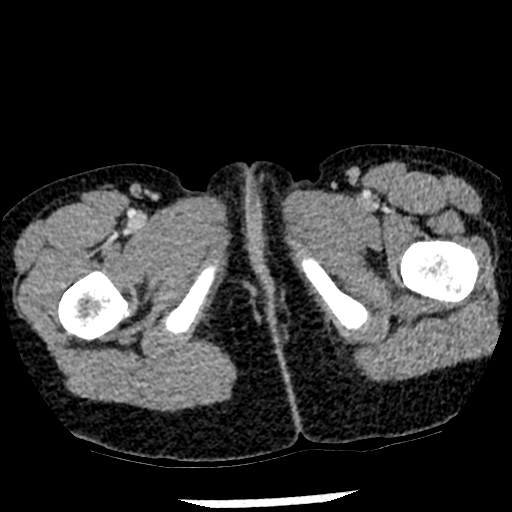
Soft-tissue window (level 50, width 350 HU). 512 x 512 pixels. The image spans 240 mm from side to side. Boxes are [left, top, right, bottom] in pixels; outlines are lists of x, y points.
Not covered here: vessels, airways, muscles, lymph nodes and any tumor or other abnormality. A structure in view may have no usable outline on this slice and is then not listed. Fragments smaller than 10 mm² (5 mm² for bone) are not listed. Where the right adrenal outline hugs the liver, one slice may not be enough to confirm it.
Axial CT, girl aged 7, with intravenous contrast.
Anatomy:
- Right proximal femur: outline 92,272 101,272 109,280 127,303 129,315 104,333 93,338 85,338 70,332 63,326 59,318 58,307 63,294 72,285
- Left proximal femur: outline 417,242 452,242 471,252 477,263 477,274 471,290 462,299 453,301 430,297 405,284 401,274 402,258 405,252
- Other bones: outline 210,267 213,268 213,276 193,320 184,331 176,333 169,330 166,326 167,318 182,302 202,272; outline 308,259 316,262 342,293 362,305 367,315 365,321 360,326 356,328 348,328 332,311 303,268 303,261
- Skin surface: outline 363,144 430,146 465,156 495,177 510,209 510,301 479,378 450,418 431,429 401,437 344,444 304,442 262,456 221,462 181,462 119,453 81,438 60,419 32,378 1,302 1,217 14,205 46,184 104,166 133,163 156,166 188,184 198,185 220,168 244,161 273,162 296,174 306,175 332,154